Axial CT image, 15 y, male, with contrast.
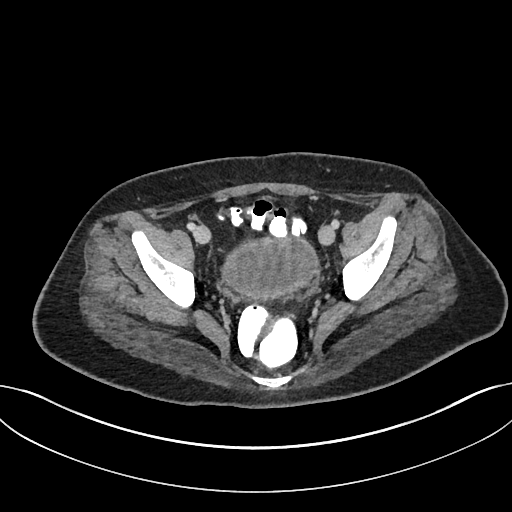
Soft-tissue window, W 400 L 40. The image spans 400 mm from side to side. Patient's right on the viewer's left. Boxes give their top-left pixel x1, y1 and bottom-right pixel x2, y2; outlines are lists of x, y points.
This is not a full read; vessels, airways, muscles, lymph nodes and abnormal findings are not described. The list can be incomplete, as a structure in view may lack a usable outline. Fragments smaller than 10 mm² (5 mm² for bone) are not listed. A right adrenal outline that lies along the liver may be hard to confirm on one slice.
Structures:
[{"structure": "large intestine", "location": ["x1=215 y1=198 x2=306 y2=235", "outline [250, 304, 261, 305, 271, 315, 281, 316, 273, 322, 269, 332, 260, 340, 258, 346, 258, 361, 253, 358, 246, 357, 240, 351, 238, 345, 237, 336, 240, 316, 243, 310]"]},
{"structure": "urinary bladder", "location": ["outline [269, 237, 305, 239, 317, 255, 317, 272, 309, 284, 292, 293, 273, 297, 241, 295, 222, 279, 224, 262, 229, 253, 241, 243]"]},
{"structure": "rectum", "location": ["x1=259 y1=319 x2=297 y2=367"]},
{"structure": "skeleton", "location": ["outline [136, 231, 143, 232, 151, 246, 164, 259, 191, 272, 194, 283, 194, 298, 188, 306, 183, 307, 171, 300, 146, 273, 131, 239, 133, 233]", "x1=254 y1=376 x2=290 y2=387", "outline [389, 216, 395, 219, 396, 230, 387, 263, 375, 283, 366, 293, 358, 299, 350, 299, 344, 291, 342, 271, 352, 259, 363, 253, 373, 244, 382, 222]"]},
{"structure": "outer skin contour", "location": ["outline [285, 152, 314, 152, 375, 160, 400, 166, 417, 176, 497, 271, 509, 297, 509, 308, 499, 329, 389, 387, 337, 401, 278, 409, 176, 405, 156, 401, 94, 381, 56, 361, 40, 346, 32, 323, 38, 296, 76, 226, 102, 195, 127, 180, 164, 168, 216, 158]"]}]